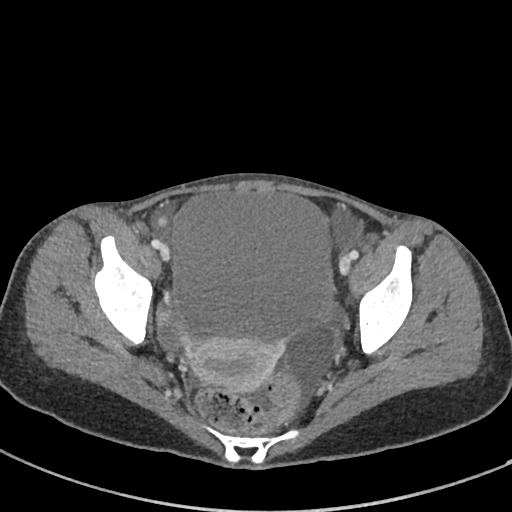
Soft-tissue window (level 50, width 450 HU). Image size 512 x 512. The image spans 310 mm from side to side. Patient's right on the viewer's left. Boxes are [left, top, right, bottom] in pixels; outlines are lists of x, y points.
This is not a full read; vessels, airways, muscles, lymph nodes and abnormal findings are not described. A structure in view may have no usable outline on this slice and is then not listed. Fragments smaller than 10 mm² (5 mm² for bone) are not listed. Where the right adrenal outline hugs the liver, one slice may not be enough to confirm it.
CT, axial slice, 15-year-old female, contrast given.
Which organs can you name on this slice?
Small intestine, gonads (ovaries), urinary bladder, uterus and cervix, rectum and large intestine.
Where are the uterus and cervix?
Outline 205,339 263,342 273,352 274,366 263,382 248,392 234,391 223,385 206,385 195,376 189,363 194,344.
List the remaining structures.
Small intestine: [156, 213, 170, 229]
Gonads (ovaries): [157, 326, 181, 350]; [284, 326, 335, 379]
Urinary bladder: outline 230,191 291,194 307,200 322,212 329,235 331,313 328,319 303,327 274,344 258,338 212,336 195,339 189,336 174,303 174,215 194,196
Rectum: outline 207,387 223,388 257,404 270,414 275,424 275,430 264,434 232,434 221,431 209,423 194,405 196,393
Large intestine: [264, 373, 300, 424]
Bones: outline 107,236 113,237 120,257 151,285 152,294 145,335 139,343 134,343 119,331 99,303 94,281 96,274 103,267 101,241; outline 208,428 224,436 240,438 271,439 282,436 291,431 295,431 297,432 297,434 287,439 281,439 270,445 266,450 264,458 260,462 255,462 252,459 252,456 258,450 257,446 242,447 239,445 234,445 233,449 239,458 236,461 231,461 225,456 225,444; outline 400,245 405,246 411,254 412,297 410,306 401,325 390,338 377,349 366,353 362,349 360,336 360,302 390,273 395,261 396,250
Skin surface: outline 241,172 279,174 308,180 385,208 427,218 448,231 481,265 510,322 510,394 481,419 413,445 349,459 266,471 234,471 168,453 129,447 84,433 22,404 1,390 1,294 20,252 40,229 84,204 128,200 193,180